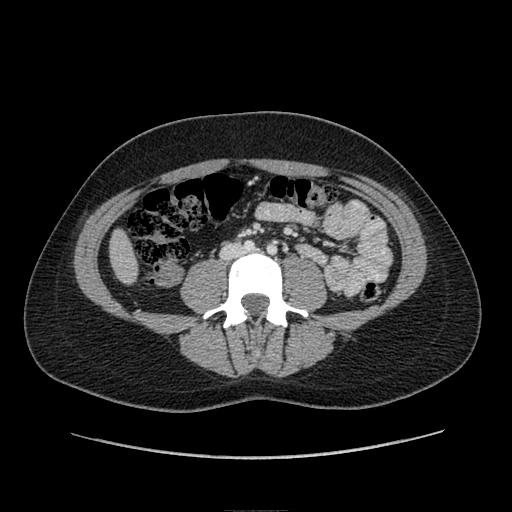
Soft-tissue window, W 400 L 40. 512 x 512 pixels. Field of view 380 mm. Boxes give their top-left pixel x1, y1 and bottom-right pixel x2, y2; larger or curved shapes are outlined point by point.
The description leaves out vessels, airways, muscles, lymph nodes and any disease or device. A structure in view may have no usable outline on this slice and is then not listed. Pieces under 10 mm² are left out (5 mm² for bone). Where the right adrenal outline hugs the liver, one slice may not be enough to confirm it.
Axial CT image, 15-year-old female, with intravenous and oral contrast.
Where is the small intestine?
Outline [352, 197, 362, 201, 372, 213, 382, 218, 388, 234, 387, 246, 393, 259, 384, 281, 367, 281, 358, 293, 347, 297, 341, 291, 331, 292, 324, 269, 298, 252, 296, 244, 303, 242, 327, 256, 352, 260, 358, 238, 354, 236, 342, 241, 317, 228, 292, 222, 264, 221, 256, 216, 256, 206, 262, 201, 279, 201, 319, 214, 329, 204, 339, 202, 342, 205]; 35.2 cm².
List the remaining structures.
- Liver: outline [118, 228, 120, 228, 124, 232, 137, 259, 138, 274, 136, 279, 131, 284, 125, 284, 119, 280, 109, 258, 110, 237, 112, 231]; 6.6 cm²
- Large intestine: outline [210, 174, 301, 176, 333, 183, 337, 195, 320, 206, 309, 206, 282, 196, 256, 196, 236, 206, 226, 227, 186, 227, 188, 251, 182, 261, 179, 281, 173, 285, 152, 287, 126, 231, 126, 220, 153, 190]; outline [370, 283, 375, 284, 378, 287, 379, 294, 374, 302, 367, 303, 362, 300, 360, 296, 360, 291, 363, 286]; 55.2 cm²
- Bones: outline [253, 253, 268, 257, 277, 264, 281, 275, 283, 301, 294, 308, 305, 310, 306, 316, 289, 309, 285, 312, 286, 325, 274, 324, 266, 317, 269, 298, 265, 294, 251, 292, 244, 294, 240, 300, 246, 316, 242, 322, 224, 327, 227, 313, 222, 309, 204, 317, 207, 311, 219, 307, 227, 300, 229, 275, 233, 263, 241, 257]
- Skin surface: outline [261, 111, 306, 114, 350, 128, 386, 150, 416, 180, 453, 231, 477, 285, 481, 320, 475, 346, 467, 360, 439, 383, 408, 398, 372, 409, 317, 409, 254, 399, 191, 413, 156, 413, 103, 401, 66, 387, 48, 376, 34, 360, 26, 341, 26, 293, 48, 238, 89, 175, 116, 148, 156, 126, 196, 116]